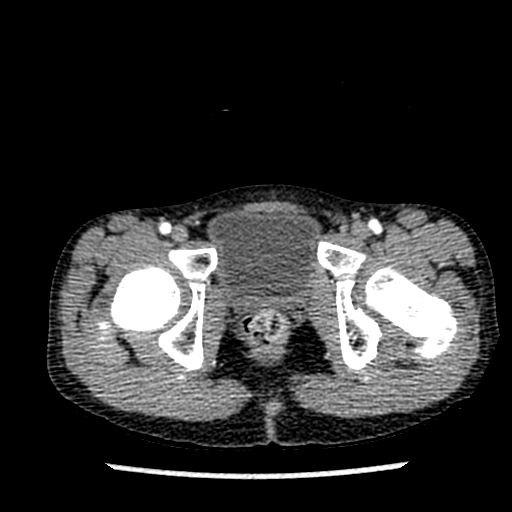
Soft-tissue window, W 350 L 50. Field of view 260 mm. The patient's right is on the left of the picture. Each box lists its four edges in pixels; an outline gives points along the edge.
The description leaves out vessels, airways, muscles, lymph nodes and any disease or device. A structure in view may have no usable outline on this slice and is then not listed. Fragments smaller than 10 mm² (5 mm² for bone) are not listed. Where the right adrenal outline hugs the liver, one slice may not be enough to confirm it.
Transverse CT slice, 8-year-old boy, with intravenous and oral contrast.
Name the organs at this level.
Upper right femur, bladder, rectum and upper left femur.
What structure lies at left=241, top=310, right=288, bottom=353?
Rectum.
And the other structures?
Upper right femur: outline (136, 269) (156, 269) (170, 275) (179, 291) (176, 309) (166, 323) (156, 328) (107, 328) (105, 323) (111, 317) (118, 288) (124, 277)
Bladder: outline (240, 211) (300, 214) (319, 225) (315, 246) (315, 283) (308, 300) (290, 306) (248, 309) (232, 309) (224, 303) (215, 281) (219, 253) (208, 232) (208, 225) (218, 214)
Upper left femur: outline (381, 271) (389, 271) (404, 278) (435, 297) (450, 310) (455, 319) (455, 334) (446, 347) (435, 352) (429, 351) (418, 337) (387, 319) (372, 305) (370, 280) (375, 273)
Remaining bones: outline (190, 282) (198, 285) (204, 284) (201, 331) (203, 359) (198, 368) (187, 371) (188, 369) (175, 361) (158, 342) (160, 335) (180, 321) (191, 307) (193, 294) (189, 285); left=168, top=248, right=217, bottom=279; outline (322, 241) (365, 256) (355, 272) (347, 278) (353, 280) (350, 292) (351, 303) (354, 309) (360, 308) (377, 324) (381, 335) (376, 345) (375, 357) (360, 369) (352, 369) (345, 363) (339, 341) (336, 283) (344, 281) (347, 278) (343, 276) (347, 274) (342, 273) (337, 276) (319, 262) (317, 252); left=416, top=346, right=436, bottom=357
Body surface (skin): outline (253, 184) (304, 186) (366, 202) (428, 204) (462, 218) (474, 230) (487, 253) (493, 273) (497, 312) (493, 349) (467, 396) (433, 421) (376, 441) (342, 447) (264, 446) (239, 451) (210, 450) (130, 431) (81, 409) (62, 396) (54, 386) (47, 367) (48, 307) (58, 258) (73, 233) (93, 218) (110, 212) (175, 204)